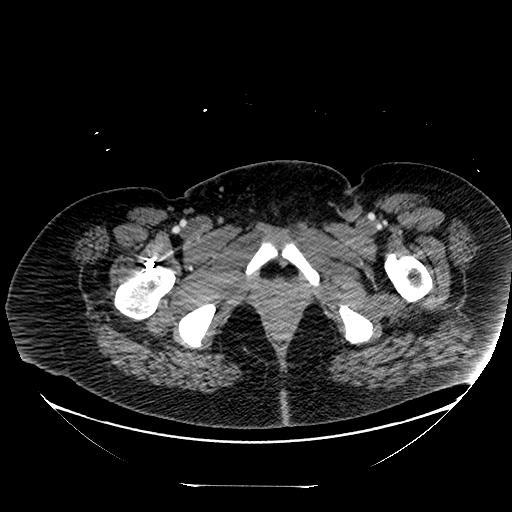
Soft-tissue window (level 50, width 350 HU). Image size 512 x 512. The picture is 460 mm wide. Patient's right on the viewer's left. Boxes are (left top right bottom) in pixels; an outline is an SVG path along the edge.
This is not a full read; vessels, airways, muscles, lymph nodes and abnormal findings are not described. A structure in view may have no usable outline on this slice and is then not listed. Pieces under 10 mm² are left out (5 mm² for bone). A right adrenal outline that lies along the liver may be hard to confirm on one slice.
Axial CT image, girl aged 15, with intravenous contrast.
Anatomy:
Rectum at (275 308 293 328). The right proximal femur is at (115 268 175 318). Left proximal femur: (384 254 432 301). Other bones at (178 304 215 346); outline M264 243H269L275 249L277 253L276 255L267 260L251 274H248L246 272V267Z; outline M289 244H292L296 247L310 266L318 274L319 279L317 285L312 284L294 263L282 255L283 250Z; (339 305 372 343). Skin surface at outline M269 160L323 164L353 182L376 164H427L464 178L500 209L511 228L510 293L492 355L470 386L421 397L347 423L270 433H238L188 427L133 413L100 399L65 377L35 367L21 356L7 315L9 284L31 243L61 210L85 196L131 186L154 188L169 196H179L217 174Z.